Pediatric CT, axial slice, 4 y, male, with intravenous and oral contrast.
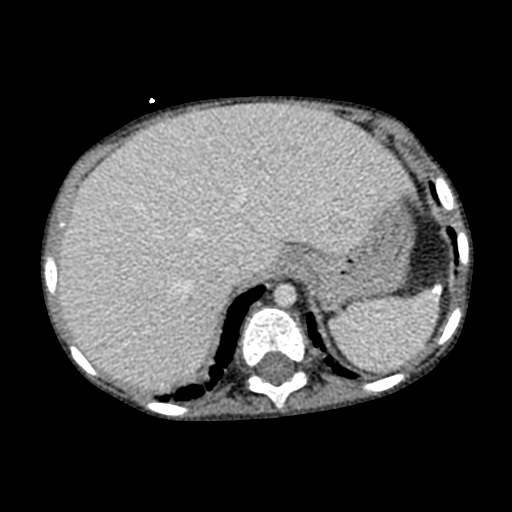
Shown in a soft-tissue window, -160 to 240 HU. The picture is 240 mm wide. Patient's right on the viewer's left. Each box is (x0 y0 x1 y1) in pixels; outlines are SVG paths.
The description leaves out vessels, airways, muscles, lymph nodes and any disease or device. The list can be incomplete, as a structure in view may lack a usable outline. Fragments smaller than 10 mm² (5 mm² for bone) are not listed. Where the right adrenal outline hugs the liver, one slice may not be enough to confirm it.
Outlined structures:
Spinal canal: (256 352 293 384)
Right lung: (213 366 220 374); outline M256 288H261L260 295L247 306V309L243 314L237 328V337L235 340V346L233 348L231 357L225 365H220L216 360V356L218 354L222 342V335L224 333L226 321L228 319V312L230 307L243 294Z; 2.7 cm²
Esophagus: (296 247 317 263)
Liver: outline M244 103H274L316 110L356 126L384 146L401 164L413 183L423 210L419 211L405 199L386 207L352 249L340 256L329 255L306 240L288 241L269 273L241 283L231 291L217 320L205 359L188 381L161 393L137 391L101 370L83 353L60 311V254L74 201L85 178L108 156L149 126L209 108Z; 135.1 cm²
Spleen: outline M436 284L442 287L433 330L423 346L402 365L380 373L369 371L355 366L339 350L327 325L328 320L361 300L394 296L411 298Z; 14.2 cm²
Stomach: outline M402 203L411 217L415 236L401 285L391 292L359 298L347 297L339 305L324 310L318 298L319 262L346 258L388 210Z; 12.7 cm²
Bones: (45 258 56 292); (71 347 95 374); (148 402 185 415); (243 309 303 365); outline M298 373H302L304 375L305 383L291 391L285 397L280 406H278L277 403L267 394L254 391L250 388L249 380L254 376L259 378L263 383H268L275 387H279L286 382H290Z; (366 374 402 391); (436 178 452 209); (439 309 460 343); (458 233 468 263)
Skin surface: outline M262 95L308 96L363 104L395 117L414 133L451 181L467 221L472 277L463 326L451 349L429 372L393 393L370 401L301 415L235 421L177 420L142 412L86 379L71 362L54 332L44 301L40 272L41 244L48 213L76 160L99 140L128 122L175 104Z